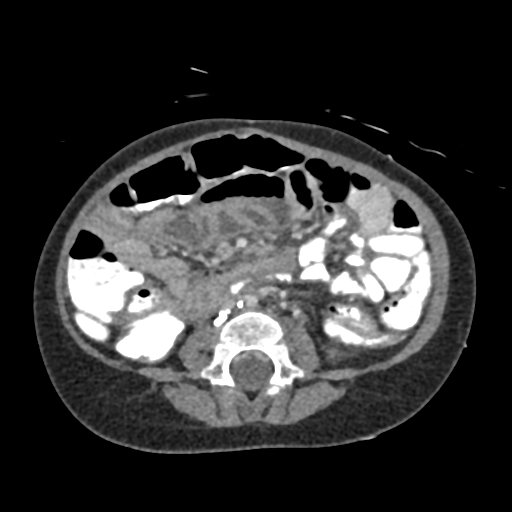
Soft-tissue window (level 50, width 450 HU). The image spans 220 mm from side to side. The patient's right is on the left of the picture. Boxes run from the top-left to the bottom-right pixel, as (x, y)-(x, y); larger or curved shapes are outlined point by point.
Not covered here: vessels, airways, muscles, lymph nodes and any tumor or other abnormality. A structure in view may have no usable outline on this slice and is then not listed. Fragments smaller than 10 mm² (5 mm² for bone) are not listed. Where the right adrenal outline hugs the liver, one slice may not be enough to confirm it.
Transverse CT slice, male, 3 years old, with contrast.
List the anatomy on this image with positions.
Small bowel: outline (311, 156) (371, 179) (400, 199) (417, 218) (425, 248) (410, 259) (407, 278) (395, 293) (381, 303) (373, 303) (355, 293) (332, 294) (317, 280) (289, 279) (246, 292) (238, 291) (218, 312) (191, 323) (161, 306) (139, 316) (126, 313) (128, 294) (145, 283) (146, 275) (139, 268) (123, 262) (98, 230) (84, 224) (85, 215) (97, 202) (105, 197) (113, 209) (130, 214) (144, 214) (165, 205) (185, 207) (220, 181) (247, 172) (279, 175) (303, 165). Large bowel: outline (81, 226) (100, 234) (123, 264) (143, 273) (144, 282) (126, 295) (127, 317) (138, 318) (161, 308) (175, 314) (185, 324) (178, 340) (160, 361) (141, 363) (123, 357) (86, 336) (77, 325) (67, 286) (66, 258) (72, 238); outline (228, 132) (267, 134) (308, 155) (302, 164) (278, 174) (250, 170) (220, 179) (184, 205) (165, 203) (144, 212) (132, 212) (117, 209) (109, 202) (109, 190) (130, 173) (193, 142); outline (424, 251) (432, 257) (431, 292) (419, 322) (403, 340) (386, 349) (364, 351) (347, 347) (322, 330) (322, 307) (326, 302) (337, 301) (361, 307) (374, 307) (384, 303) (405, 285) (412, 268) (412, 259). Left kidney at (321, 340)-(353, 361). Bone at outline (246, 312) (258, 312) (277, 322) (282, 335) (276, 343) (285, 346) (289, 361) (303, 373) (301, 376) (293, 377) (289, 384) (280, 386) (276, 393) (267, 392) (273, 385) (270, 379) (275, 371) (274, 363) (260, 349) (241, 350) (231, 359) (228, 371) (234, 383) (232, 386) (213, 384) (208, 377) (201, 374) (214, 359) (215, 347) (221, 342) (222, 328). Body surface (skin) at outline (195, 120) (299, 121) (342, 130) (414, 172) (452, 210) (466, 234) (473, 255) (476, 280) (474, 311) (467, 340) (453, 369) (430, 400) (411, 417) (379, 435) (342, 445) (172, 454) (133, 449) (109, 441) (83, 425) (64, 404) (45, 368) (34, 326) (34, 279) (45, 242) (72, 196) (108, 158) (149, 133).